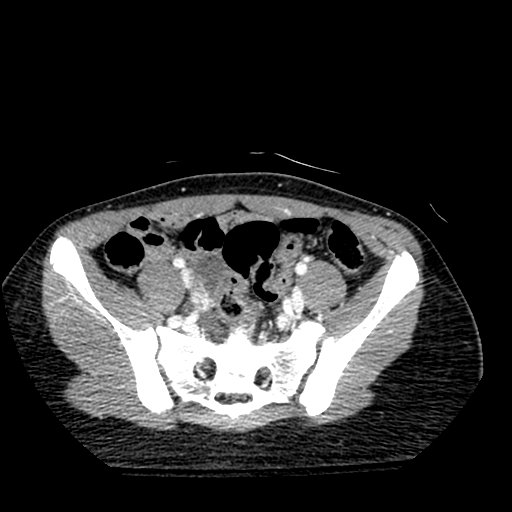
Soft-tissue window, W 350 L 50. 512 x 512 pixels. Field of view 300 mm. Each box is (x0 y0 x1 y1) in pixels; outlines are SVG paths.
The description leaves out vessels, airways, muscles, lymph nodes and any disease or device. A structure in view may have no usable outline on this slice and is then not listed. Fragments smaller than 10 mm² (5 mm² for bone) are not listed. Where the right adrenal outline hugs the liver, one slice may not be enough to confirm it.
Axial CT, female aged 13, IV contrast given.
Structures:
Large bowel: (102 230 145 275); outline M256 219L269 220L276 223L281 232L298 235L304 248L295 260L293 285L284 299L268 305L261 319L230 326L221 320L215 306V293L226 285L229 278V268L220 251L229 229Z; (326 218 365 275)
Small bowel: outline M233 209H244L272 217H314L321 221L322 227L317 233L305 234L283 231L277 222L270 219L243 220L225 231L219 254L210 253L192 263L181 255H176L169 261H149L143 242L125 229L130 220L147 213L210 216Z with a hole M152 219L162 226L182 227L177 236L180 245L178 249L174 250L171 247L166 234L152 229Z
Gonad: (192 255 227 289)
Bone: outline M59 237L73 244L96 299L110 315L133 330L151 327L155 331L160 325L190 338L205 339L219 345L241 328L246 330L243 333L253 346H261L286 341L303 322L310 321L320 324L325 330L316 341L315 359L287 401H271L233 419L227 414L215 413L198 401H184L158 363V371L173 404L159 413L153 412L138 397L131 362L111 322L54 270L50 254Z with a hole M204 357L215 365L213 377L205 382L199 380L192 369Z with a hole M263 366L273 376L272 387L266 392L253 383L256 371Z with a hole M219 391L248 392L253 398L244 404L222 405L213 398Z; outline M404 251L413 258L418 269L415 286L379 321L355 351L342 370L330 404L320 413L309 415L299 397L317 363L324 340L329 337L340 338L368 315L377 302L395 257Z
Body surface (skin): outline M230 172L292 174L402 214L428 236L461 289L479 331L483 372L445 428L397 468L288 477L125 475L84 446L56 416L34 384L16 346L1 287L10 269L32 241L58 217L88 204L175 178Z